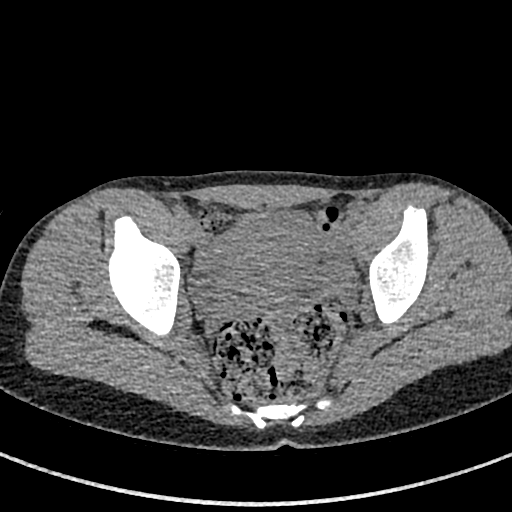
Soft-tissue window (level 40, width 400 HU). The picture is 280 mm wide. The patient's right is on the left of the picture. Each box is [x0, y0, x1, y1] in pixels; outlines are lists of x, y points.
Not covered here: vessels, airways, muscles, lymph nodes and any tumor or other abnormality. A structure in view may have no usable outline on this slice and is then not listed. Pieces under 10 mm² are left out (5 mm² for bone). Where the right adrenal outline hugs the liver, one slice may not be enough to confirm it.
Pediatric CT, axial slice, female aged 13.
On this slice:
- Gonad: [187, 265, 237, 315]; area 6.1 cm²
- Uterus with cervix: outline 235,226 313,231 337,238 351,258 353,271 336,283 331,291 283,318 272,313 249,311 223,315 239,296 236,275 228,267 197,261 196,256 208,243; area 28.4 cm²
- Large bowel: [197, 203, 233, 232]; outline 348,280 355,282 358,286 353,325 343,337 332,364 327,367 314,365 296,351 290,334 290,322 297,313 329,296 339,285; [318, 201, 345, 232]; area 15.6 cm²
- Rectum: outline 250,314 269,316 283,324 294,352 325,375 326,390 322,395 301,402 241,406 226,394 210,365 210,336 220,321; area 23.4 cm²
- Bladder: [236, 209, 316, 229]; area 4.0 cm²
- Bone: outline 124,216 132,220 145,238 167,248 179,265 175,314 165,334 155,333 132,317 112,289 108,266 114,251 115,222; [233, 408, 239, 413]; outline 270,405 303,405 304,407 296,413 283,418 270,418 262,416 261,419 265,423 265,425 263,427 258,427 247,413 255,414 258,408; [292, 416, 303, 426]; [318, 401, 329, 408]; outline 409,206 423,209 426,215 426,273 414,301 395,321 385,323 376,311 369,269 373,259 400,232 404,211
- Body surface (skin): outline 232,170 342,176 396,172 426,174 466,190 509,219 510,396 434,425 372,441 316,449 214,451 155,443 99,430 1,393 1,274 23,237 42,217 84,192 120,178 187,176